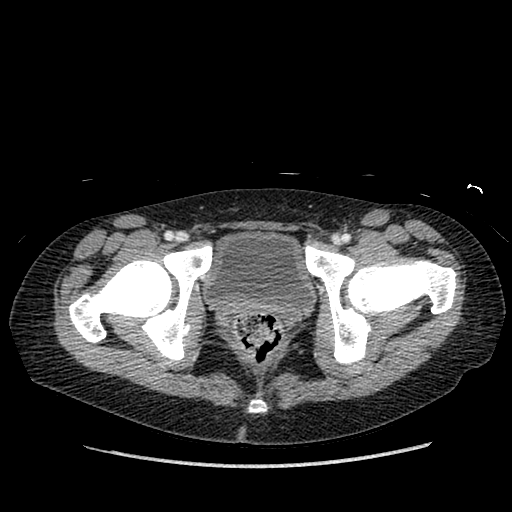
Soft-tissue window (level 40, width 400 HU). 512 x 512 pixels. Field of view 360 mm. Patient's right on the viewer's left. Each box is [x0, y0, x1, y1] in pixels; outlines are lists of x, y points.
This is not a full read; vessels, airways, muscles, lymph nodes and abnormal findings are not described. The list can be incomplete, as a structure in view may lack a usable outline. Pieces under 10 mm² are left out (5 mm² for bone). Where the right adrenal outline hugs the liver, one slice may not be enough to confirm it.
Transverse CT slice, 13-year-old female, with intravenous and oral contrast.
On this slice:
Right proximal femur at outline 139,260 154,262 167,274 170,290 165,304 157,313 147,317 132,317 101,310 98,312 98,320 105,335 96,342 89,341 76,328 70,315 70,306 84,295 97,294 123,267. Urinary bladder at outline 250,231 283,234 298,242 315,293 315,301 309,311 295,312 259,305 215,308 207,304 203,289 214,263 218,242 226,236. The rectum is at [232, 309, 285, 373]. Left proximal femur: outline 421,262 451,268 454,272 453,298 450,307 445,311 433,313 431,311 433,303 427,293 386,311 362,311 352,301 349,287 360,268 370,266 397,268. The other bones are at outline 206,245 211,247 212,252 210,267 202,276 198,276 194,280 183,323 185,326 189,326 187,333 182,337 184,354 179,360 172,360 162,354 142,326 151,316 161,314 168,309 173,310 179,301 179,282 164,265 164,257 170,253 201,248; [249, 400, 265, 411]; outline 307,246 347,256 354,262 353,269 344,277 340,286 339,302 345,310 354,306 366,314 364,319 370,330 367,333 364,354 358,360 342,363 334,356 335,334 328,292 323,280 312,274 306,266 305,249. Skin surface at outline 236,188 295,188 382,204 420,204 462,224 489,256 503,293 503,318 489,357 464,375 447,394 408,415 354,435 291,446 214,443 172,435 87,405 44,387 32,378 12,332 10,311 29,268 55,238 72,226 98,216.